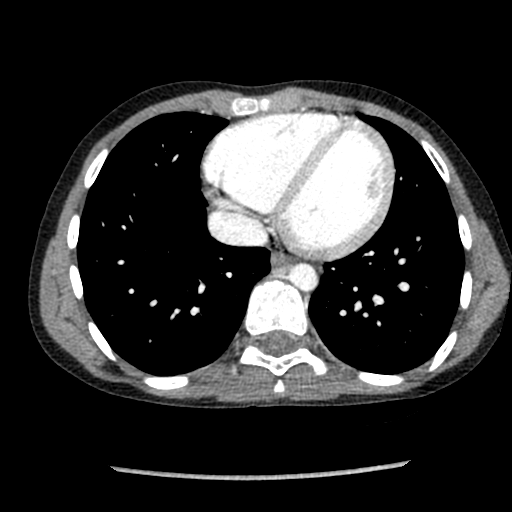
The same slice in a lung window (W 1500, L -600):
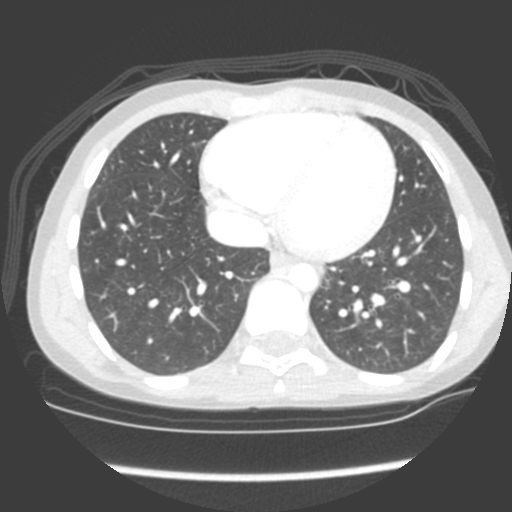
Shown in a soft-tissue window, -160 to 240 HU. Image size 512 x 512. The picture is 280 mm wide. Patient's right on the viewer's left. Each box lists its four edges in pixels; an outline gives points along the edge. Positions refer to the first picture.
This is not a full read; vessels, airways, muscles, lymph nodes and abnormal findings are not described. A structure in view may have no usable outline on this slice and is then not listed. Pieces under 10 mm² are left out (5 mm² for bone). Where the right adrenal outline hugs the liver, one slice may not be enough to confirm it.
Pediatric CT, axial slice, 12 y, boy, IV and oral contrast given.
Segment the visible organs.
- Right lung: outline (176, 112) (193, 112) (226, 121) (207, 142) (199, 160) (199, 190) (205, 201) (205, 226) (213, 239) (226, 246) (265, 249) (269, 253) (269, 270) (252, 285) (243, 317) (229, 343) (216, 358) (189, 371) (157, 375) (122, 357) (92, 317) (86, 305) (78, 264) (78, 238) (88, 193) (113, 149) (144, 122) with a hole (200, 280) (206, 284) (202, 294) (197, 293) with a hole (193, 305) (200, 307) (195, 316) (189, 313) with a hole (175, 307) (181, 311) (171, 320) (169, 316)
- Heart: outline (302, 111) (339, 114) (364, 122) (383, 138) (393, 164) (390, 201) (381, 223) (356, 248) (329, 260) (300, 257) (283, 248) (264, 245) (235, 233) (212, 209) (202, 183) (204, 153) (220, 131) (255, 116)
- Spinal canal: outline (276, 331) (284, 332) (288, 334) (291, 338) (291, 348) (285, 353) (279, 355) (270, 353) (265, 346) (266, 337) (272, 332)
- Esophagus: left=271, top=250, right=287, bottom=265
- Left lung: outline (367, 118) (379, 118) (393, 124) (410, 136) (425, 153) (447, 192) (463, 252) (459, 299) (447, 334) (424, 361) (394, 373) (368, 371) (338, 357) (320, 336) (309, 310) (310, 300) (326, 270) (334, 271) (333, 262) (346, 258) (365, 245) (383, 225) (392, 204) (397, 171) (394, 154) (382, 133) with a hole (369, 249) (376, 253) (370, 258) (363, 258) (362, 253) with a hole (402, 256) (407, 261) (399, 266) (396, 261) with a hole (402, 279) (410, 284) (407, 292) (401, 292) (394, 286) with a hole (373, 293) (382, 295) (386, 302) (375, 308) (370, 299) with a hole (357, 299) (362, 301) (362, 310) (370, 313) (367, 318) (353, 312) (353, 303)
- Skeleton: left=67, top=216, right=79, bottom=248; left=69, top=266, right=82, bottom=297; outline (103, 150) (106, 150) (107, 152) (105, 158) (93, 182) (87, 187) (84, 183) (85, 174) (92, 162); outline (89, 323) (92, 323) (97, 328) (109, 346) (114, 359) (107, 356) (95, 342) (89, 331); outline (179, 376) (185, 377) (187, 379) (187, 382) (185, 385) (178, 388) (158, 389) (152, 387) (145, 381) (147, 378) (152, 377); outline (237, 99) (255, 100) (257, 102) (257, 110) (252, 113) (235, 113) (232, 108) (232, 103); outline (250, 346) (256, 348) (265, 355) (270, 355) (275, 358) (293, 353) (300, 348) (305, 348) (323, 363) (325, 371) (321, 374) (318, 374) (314, 370) (312, 365) (305, 361) (301, 361) (290, 366) (282, 374) (276, 375) (267, 367) (262, 365) (243, 363) (241, 361) (244, 351); outline (273, 281) (293, 287) (299, 294) (301, 301) (306, 305) (304, 308) (306, 325) (302, 334) (280, 328) (256, 334) (252, 334) (248, 330) (246, 319) (250, 299) (255, 288) (266, 282); left=260, top=99, right=269, bottom=109; left=274, top=381, right=283, bottom=391; outline (361, 373) (397, 376) (401, 378) (401, 380) (396, 384) (387, 386) (374, 385) (361, 379) (359, 376); outline (423, 141) (430, 145) (443, 160) (448, 170) (448, 181) (446, 181) (439, 173) (426, 152) (422, 144); outline (453, 332) (456, 334) (456, 338) (451, 349) (441, 363) (431, 370) (430, 367) (436, 353); left=459, top=216, right=471, bottom=248; left=460, top=273, right=471, bottom=307
- Outer skin contour: outline (192, 80) (243, 85) (290, 80) (352, 82) (397, 96) (425, 113) (443, 129) (485, 186) (510, 240) (510, 299) (495, 341) (474, 368) (446, 387) (413, 399) (329, 407) (217, 409) (161, 405) (106, 393) (74, 377) (47, 355) (32, 328) (28, 282) (38, 228) (66, 163) (84, 136) (124, 101) (154, 86)